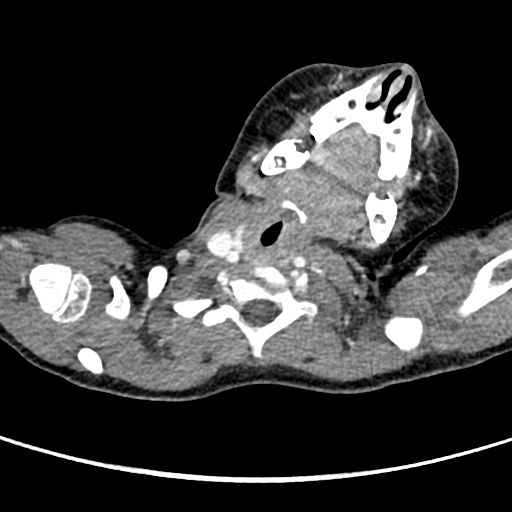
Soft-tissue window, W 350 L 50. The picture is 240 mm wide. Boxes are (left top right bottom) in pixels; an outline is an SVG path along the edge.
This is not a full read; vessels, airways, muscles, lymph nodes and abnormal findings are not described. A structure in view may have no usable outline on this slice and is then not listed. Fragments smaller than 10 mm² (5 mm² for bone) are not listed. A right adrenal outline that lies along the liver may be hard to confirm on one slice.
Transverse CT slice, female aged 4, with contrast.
Structures:
- Vertebral canal: (245 300 274 322)
- Esophagus: (245 247 269 265)
- Bone: outline M43 264H56L69 268L71 271V281L76 274H80L87 279L90 286L88 299L83 313L77 318L68 321L56 320L53 318L52 313L44 311L41 307L30 282V274L34 268Z; (78 348 102 373); (106 277 129 318); (148 266 166 298); (174 299 210 317); outline M240 279L255 284L272 296L288 291L297 302L313 304L315 312L312 315L304 313L273 333L264 341L259 352L260 354L257 356L254 354V347L246 334L230 317L211 325H206L203 322L206 313L216 310L223 305H230L238 313V319L244 325L256 331L258 328L271 323L282 312L281 303L268 297H254L239 301L234 295L230 283Z; (256 267 285 284); outline M286 139L300 140L295 141L293 143L296 150L302 153L308 152L310 156L297 168H286L279 173L272 175L265 174L261 170L262 162L276 144Z; outline M285 201L291 202L300 211L304 213L306 216L304 222L300 220L298 213L294 209L284 207L282 205Z; (296 274 306 285); outline M375 77L376 80L366 95L364 108L372 111L380 107L384 111L382 121L385 124L397 119L402 114L400 111L395 112L397 108L405 107L414 95L407 169L401 177L394 175L388 180L378 176L381 165V138L375 133H368L359 122H350L319 144L310 132L313 124L311 118L323 106Z; (365 192 397 243); (386 317 421 349); outline M509 250L510 258L500 262L492 269L489 283L492 286H498L510 280V287L492 300L464 315L460 311V309L471 293L479 271L487 263Z
- Body surface (skin): outline M318 63L392 65L411 73L456 153L458 183L451 209L452 219L463 226H476L510 212V353L465 369L363 393L335 394L278 385H251L194 400L148 401L74 385L36 367L1 343V225L40 226L71 216L90 215L117 222L154 242L177 240L195 226L208 206L222 166L256 103L287 74Z